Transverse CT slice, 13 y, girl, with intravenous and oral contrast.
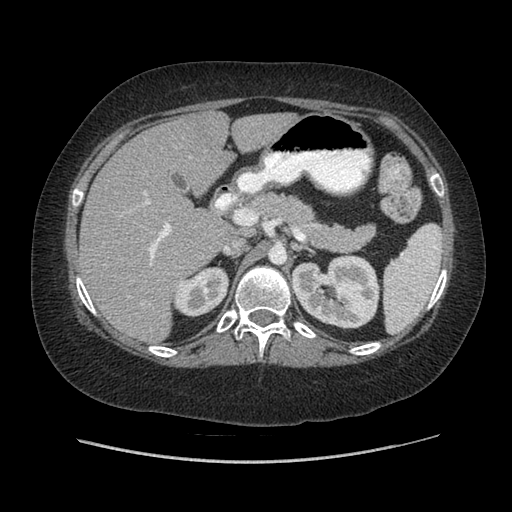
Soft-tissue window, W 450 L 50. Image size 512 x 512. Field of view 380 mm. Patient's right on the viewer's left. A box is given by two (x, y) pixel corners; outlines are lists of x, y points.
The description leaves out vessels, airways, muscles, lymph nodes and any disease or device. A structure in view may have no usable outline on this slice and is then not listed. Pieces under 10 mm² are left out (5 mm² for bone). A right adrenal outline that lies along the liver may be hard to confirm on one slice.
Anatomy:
Liver at outline (215, 111) (224, 112) (229, 117) (230, 130) (237, 118) (245, 116) (295, 112) (297, 117) (252, 153) (240, 152) (231, 131) (228, 132) (223, 149) (235, 151) (235, 158) (201, 198) (189, 197) (195, 207) (211, 210) (230, 223) (233, 230) (206, 264) (186, 275) (173, 288) (172, 325) (167, 337) (156, 343) (140, 341) (109, 322) (84, 279) (79, 237) (86, 198) (101, 168) (134, 136) (164, 122) with a hole (173, 169) (188, 181) (186, 194) (171, 183) (169, 173); 140.3 cm². Gallbladder: (170, 170)-(188, 193); 1.6 cm². Right kidney: (174, 267)-(228, 316); 10.6 cm². The duodenum is at (210, 184)-(239, 215); 3.9 cm². Stomach at outline (314, 114) (341, 118) (366, 137) (371, 146) (372, 162) (364, 183) (351, 193) (333, 194) (320, 188) (303, 173) (291, 183) (265, 188) (254, 194) (240, 191) (235, 182) (236, 174) (243, 168) (256, 167) (267, 145) (304, 116); 40.6 cm². The pancreas is at outline (265, 193) (288, 194) (298, 198) (309, 207) (313, 217) (321, 223) (355, 227) (373, 222) (375, 232) (368, 243) (351, 252) (316, 247) (293, 220) (265, 218) (252, 208) (251, 200); 17.0 cm². The spinal canal is at (251, 309)-(274, 325). The left adrenal gland is at (290, 241)-(315, 254). Left kidney: outline (342, 256) (357, 256) (365, 260) (372, 267) (378, 285) (372, 316) (356, 327) (332, 324) (315, 317) (301, 304) (293, 286) (293, 273) (299, 265) (311, 262) (324, 274) (328, 271) (330, 262); 26.1 cm². The large intestine is at (378, 150)-(422, 223); 13.3 cm². The spleen is at outline (428, 222) (437, 224) (442, 234) (437, 278) (421, 310) (401, 331) (391, 334) (385, 327) (383, 273) (388, 264) (404, 250) (411, 234); 24.1 cm². Bones: (73, 189)-(82, 206); outline (77, 278) (81, 280) (89, 296) (95, 313) (87, 307) (79, 296) (76, 284); (149, 346)-(175, 356); outline (232, 310) (235, 311) (237, 316) (226, 329) (223, 331) (218, 331) (218, 324) (222, 316) (225, 313); outline (258, 267) (270, 268) (283, 278) (289, 292) (289, 303) (282, 315) (266, 308) (259, 308) (251, 311) (247, 316) (248, 319) (260, 327) (277, 323) (281, 319) (284, 325) (293, 333) (291, 337) (286, 337) (282, 333) (272, 332) (266, 340) (261, 356) (259, 354) (259, 340) (253, 332) (245, 331) (239, 340) (236, 339) (234, 332) (240, 324) (240, 309) (236, 301) (238, 286) (248, 272); outline (297, 322) (309, 328) (315, 335) (313, 337) (306, 337) (302, 335) (294, 325); (351, 343)-(379, 354); outline (443, 270) (445, 271) (445, 284) (442, 292) (431, 306) (428, 307) (432, 292); (430, 174)-(445, 195). Skin surface at outline (212, 60) (238, 63) (318, 62) (379, 74) (406, 90) (455, 149) (477, 201) (485, 251) (485, 280) (479, 307) (461, 345) (442, 372) (418, 392) (354, 417) (275, 427) (247, 427) (115, 407) (74, 387) (51, 362) (34, 319) (30, 270) (36, 210) (54, 163) (90, 111) (126, 80) (161, 66).